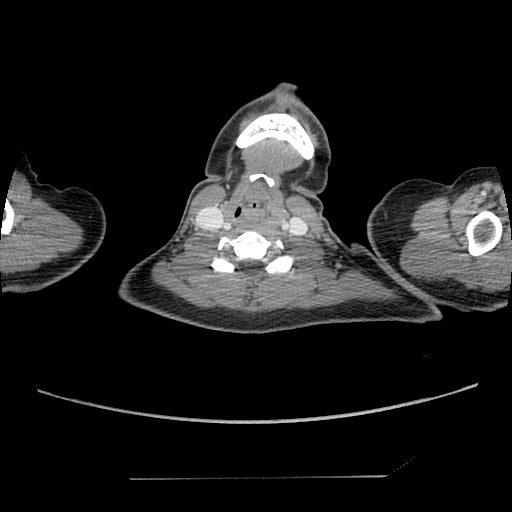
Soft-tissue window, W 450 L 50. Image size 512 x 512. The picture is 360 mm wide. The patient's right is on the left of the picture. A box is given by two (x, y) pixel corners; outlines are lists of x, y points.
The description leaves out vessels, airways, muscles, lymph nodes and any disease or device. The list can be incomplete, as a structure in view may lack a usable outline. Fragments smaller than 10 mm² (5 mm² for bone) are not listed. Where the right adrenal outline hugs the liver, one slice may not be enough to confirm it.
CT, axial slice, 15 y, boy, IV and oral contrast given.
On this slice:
| Structure | Location |
|---|---|
| Spinal canal | outline (247, 258) (262, 260) (264, 262) (263, 268) (252, 277) (245, 275) (238, 267) (238, 262) |
| Bones | outline (7, 201) (13, 210) (14, 220) (9, 232) (3, 233) (1, 229) (2, 227) (0, 218) (1, 213) (5, 210) (5, 204); outline (215, 258) (221, 258) (229, 262) (233, 266) (233, 270) (231, 272) (216, 271) (211, 265); outline (245, 231) (254, 231) (270, 243) (266, 248) (266, 252) (260, 258) (258, 259) (247, 257) (238, 259) (238, 256) (234, 251) (234, 247) (228, 240) (220, 249) (218, 248) (219, 243) (224, 238) (231, 241); outline (272, 113) (285, 113) (297, 121) (311, 140) (313, 153) (310, 158) (306, 159) (286, 140) (278, 139) (276, 137) (264, 137) (246, 148) (241, 148) (236, 143) (240, 134) (256, 118); (256, 173)-(273, 182); outline (284, 256) (288, 256) (292, 259) (291, 265) (286, 272) (275, 271) (273, 273) (270, 273) (266, 269) (266, 266) (270, 262) (279, 257); (275, 240)-(282, 247); outline (482, 211) (491, 212) (496, 216) (501, 223) (502, 231) (499, 240) (492, 248) (482, 254) (473, 255) (468, 249) (469, 242) (466, 234) (466, 229) (470, 221) |
| Skin surface | outline (22, 163) (29, 165) (42, 181) (52, 186) (81, 188) (93, 195) (103, 209) (105, 232) (97, 250) (78, 269) (46, 287) (19, 293) (1, 286) (0, 216) (14, 173); outline (282, 84) (289, 84) (300, 91) (325, 131) (330, 160) (321, 202) (330, 226) (346, 242) (357, 243) (364, 239) (372, 210) (386, 193) (402, 182) (424, 179) (444, 183) (472, 168) (493, 170) (510, 215) (511, 278) (510, 295) (505, 303) (490, 311) (449, 309) (426, 322) (353, 321) (264, 333) (237, 333) (170, 319) (126, 301) (120, 292) (124, 277) (137, 263) (160, 248) (176, 230) (188, 198) (204, 174) (210, 150) (222, 127) (243, 105) |